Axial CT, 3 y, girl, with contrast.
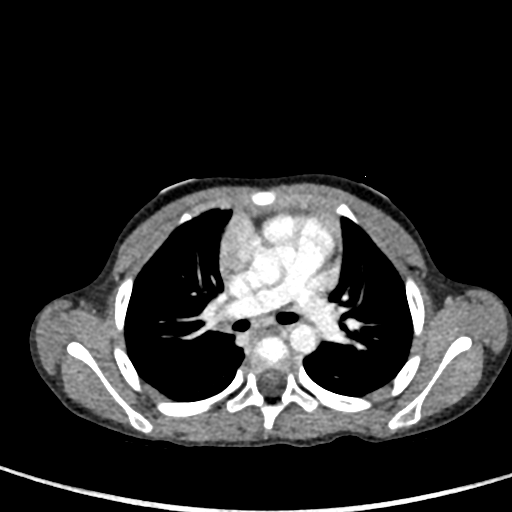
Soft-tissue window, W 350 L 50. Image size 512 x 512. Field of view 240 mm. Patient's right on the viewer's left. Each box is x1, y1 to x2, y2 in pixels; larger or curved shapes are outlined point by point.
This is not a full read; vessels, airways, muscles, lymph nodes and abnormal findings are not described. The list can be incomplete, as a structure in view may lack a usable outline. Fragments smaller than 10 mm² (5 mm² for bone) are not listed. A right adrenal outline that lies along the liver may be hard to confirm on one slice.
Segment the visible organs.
| Structure | Location |
|---|---|
| Right lung | outline [211, 209, 226, 210, 229, 218, 221, 233, 218, 249, 222, 288, 200, 313, 202, 325, 199, 331, 231, 334, 243, 352, 243, 359, 222, 390, 202, 399, 180, 401, 166, 396, 139, 375, 126, 346, 126, 312, 134, 282, 144, 265, 176, 228]; area 32.4 cm² |
| Thymus | outline [239, 207, 245, 209, 252, 215, 257, 226, 254, 229, 249, 229, 244, 234, 237, 253, 237, 263, 226, 283, 224, 282, 220, 272, 220, 251, 226, 228, 234, 211]; outline [306, 202, 320, 204, 336, 215, 340, 226, 340, 243, 337, 242, 333, 232, 326, 224, 309, 214, 301, 212, 301, 206]; area 4.5 cm² |
| Heart | outline [282, 213, 308, 215, 329, 229, 335, 242, 341, 245, 337, 282, 321, 307, 289, 305, 233, 319, 224, 307, 242, 241, 250, 230, 258, 229, 267, 218]; area 20.1 cm² |
| Esophagus | x1=250 y1=326 x2=278 y2=338 |
| Vertebral canal | x1=257 y1=370 x2=286 y2=397 |
| Left lung | outline [346, 219, 365, 233, 396, 271, 403, 284, 411, 318, 411, 341, 399, 370, 385, 383, 359, 395, 327, 389, 317, 383, 304, 367, 304, 360, 325, 342, 352, 346, 359, 351, 367, 348, 361, 340, 360, 331, 364, 323, 353, 315, 361, 299, 346, 304, 350, 298, 347, 289, 336, 301, 331, 299, 342, 272, 342, 223]; area 21.7 cm² |
| Bone | outline [72, 342, 77, 342, 87, 350, 103, 376, 117, 394, 130, 408, 138, 413, 151, 425, 151, 429, 149, 431, 144, 431, 140, 428, 135, 427, 131, 423, 126, 411, 109, 392, 99, 376, 92, 368, 84, 361, 71, 355, 68, 352, 67, 347]; outline [116, 349, 121, 350, 126, 355, 133, 366, 137, 375, 139, 389, 133, 388, 123, 376, 115, 358, 114, 353]; x1=115 y1=279 x2=131 y2=329; outline [238, 370, 240, 370, 242, 373, 242, 381, 240, 384, 229, 393, 211, 403, 204, 411, 188, 416, 171, 416, 162, 412, 158, 407, 161, 403, 196, 402, 211, 398, 222, 392, 233, 381]; outline [250, 373, 253, 374, 255, 378, 256, 388, 263, 399, 261, 405, 249, 404, 245, 405, 240, 409, 230, 411, 227, 408, 228, 402, 233, 400, 246, 387, 248, 382, 248, 375]; x1=252 y1=192 x2=274 y2=205; x1=256 y1=338 x2=286 y2=363; outline [290, 374, 293, 376, 297, 387, 313, 399, 317, 404, 312, 410, 308, 411, 296, 401, 291, 400, 285, 404, 275, 416, 271, 427, 267, 428, 264, 425, 265, 420, 262, 408, 268, 406, 276, 407, 283, 404, 282, 396, 286, 390, 288, 376]; outline [300, 367, 302, 367, 307, 376, 321, 388, 334, 394, 359, 398, 367, 402, 369, 406, 361, 410, 348, 412, 335, 409, 322, 403, 316, 395, 305, 387, 300, 381]; x1=337 y1=204 x2=355 y2=220; outline [462, 336, 468, 337, 471, 340, 471, 345, 466, 350, 461, 351, 455, 355, 446, 364, 435, 379, 421, 403, 420, 417, 413, 423, 406, 423, 391, 428, 389, 426, 390, 421, 427, 387, 436, 373, 449, 347, 458, 338]; outline [416, 356, 419, 358, 419, 362, 413, 377, 399, 393, 393, 395, 392, 392, 394, 389, 394, 381, 397, 375, 406, 363]; x1=406 y1=281 x2=424 y2=334 |
| Body surface (skin) | outline [290, 174, 340, 176, 386, 198, 409, 219, 441, 271, 455, 280, 488, 290, 510, 304, 510, 363, 468, 411, 440, 427, 391, 441, 345, 438, 313, 447, 181, 447, 131, 437, 97, 425, 71, 411, 52, 392, 40, 376, 30, 352, 30, 332, 38, 313, 53, 300, 89, 282, 100, 271, 126, 224, 148, 201, 177, 192, 190, 184, 198, 184, 211, 176, 264, 178] |